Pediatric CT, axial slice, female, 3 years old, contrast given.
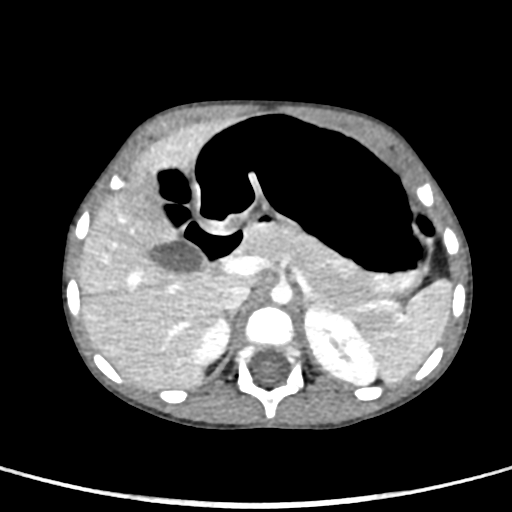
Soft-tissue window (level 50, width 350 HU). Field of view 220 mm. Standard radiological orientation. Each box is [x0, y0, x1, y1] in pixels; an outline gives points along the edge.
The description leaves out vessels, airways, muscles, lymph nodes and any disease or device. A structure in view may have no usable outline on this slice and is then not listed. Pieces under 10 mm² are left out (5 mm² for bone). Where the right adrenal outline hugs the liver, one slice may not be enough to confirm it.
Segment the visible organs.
The spinal canal is at outline 260,349 276,349 281,351 288,358 290,371 285,381 280,385 263,386 255,382 251,377 248,370 248,360 253,353. The liver is at outline 219,119 225,122 203,137 193,151 188,168 166,165 155,170 157,196 175,235 151,243 142,253 151,266 170,274 216,272 256,276 257,279 237,311 223,313 212,320 191,347 190,363 204,370 199,382 175,390 143,388 122,376 90,339 84,322 79,279 82,249 98,208 126,182 133,164 146,149 180,128. Gallbladder: outline 175,238 179,238 187,242 202,254 205,264 201,270 194,273 170,272 153,265 147,259 144,252 148,247 158,242. Spleen at outline 441,278 451,283 453,291 447,319 437,343 410,374 398,381 384,381 371,342 373,336 396,323 402,323 406,317 408,300. Stomach: outline 268,110 297,114 361,138 403,178 414,201 413,226 426,245 427,254 424,272 411,291 391,296 345,281 328,267 303,235 260,201 247,219 232,227 209,227 198,219 192,176 197,149 208,136 226,124 248,114. Pancreas: outline 262,226 279,227 296,234 335,279 354,290 375,296 358,306 361,311 385,312 392,317 392,322 366,338 353,319 315,300 311,285 291,255 285,254 275,262 248,253 246,243 250,234. Duodenum: outline 193,218 204,227 212,230 224,231 243,227 245,230 243,239 238,248 232,254 218,263 211,264 201,250 185,239 181,234 186,224. The small intestine is at [245, 203, 282, 232]. Large intestine at outline 165,167 183,168 190,173 193,212 191,217 178,232 173,227 158,192 156,177 157,171 160,168; [414, 209, 437, 245]. The right kidney is at outline 219,317 224,319 230,330 226,346 221,355 216,360 207,366 200,367 192,362 192,351 205,331. Left kidney at outline 311,308 329,310 344,316 355,325 361,336 369,342 373,352 377,367 377,377 373,382 368,385 348,383 332,375 320,365 310,349 304,330 305,313. Skeleton: [68, 283, 79, 311]; [76, 216, 89, 236]; [96, 357, 117, 380]; [109, 177, 121, 189]; [163, 390, 184, 402]; outline 246,349 250,351 245,360 245,366 254,384 263,390 269,391 282,386 287,381 292,371 296,368 301,374 301,385 299,388 296,391 283,397 278,402 275,411 271,415 266,412 263,404 255,396 245,392 240,387 238,380 240,371 240,357 242,352; outline 262,308 276,308 288,316 291,322 291,335 287,341 283,343 261,343 253,341 249,338 247,334 247,325 250,317 256,311; [357, 388, 379, 399]; [418, 186, 432, 203]; [418, 350, 441, 376]; [444, 231, 457, 251]; [452, 288, 463, 313]. Outer skin contour: outline 202,100 311,102 349,108 378,118 394,128 423,161 449,201 465,236 471,258 473,297 467,328 453,360 439,378 416,397 386,413 337,429 200,429 173,423 133,407 111,393 90,372 76,348 62,303 62,260 74,213 108,161 141,122 167,108.